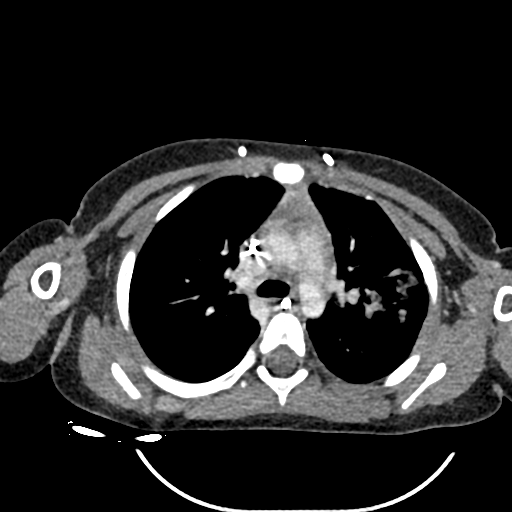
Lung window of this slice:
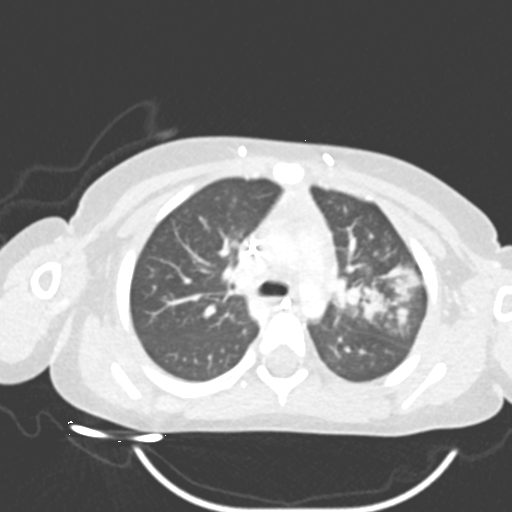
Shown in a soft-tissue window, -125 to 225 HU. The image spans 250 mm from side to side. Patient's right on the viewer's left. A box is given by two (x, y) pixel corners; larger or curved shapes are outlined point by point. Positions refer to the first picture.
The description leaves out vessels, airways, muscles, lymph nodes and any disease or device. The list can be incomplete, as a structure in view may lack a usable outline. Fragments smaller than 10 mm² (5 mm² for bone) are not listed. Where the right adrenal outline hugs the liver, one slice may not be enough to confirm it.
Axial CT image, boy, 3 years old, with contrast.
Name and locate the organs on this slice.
The vertebral canal is at outline (281, 348) (289, 350) (295, 358) (293, 370) (286, 375) (274, 374) (270, 370) (268, 364) (270, 355) (274, 351). The right lung is at outline (233, 176) (246, 180) (267, 178) (275, 184) (275, 202) (261, 222) (240, 243) (230, 243) (226, 237) (219, 251) (221, 256) (227, 256) (232, 247) (236, 248) (236, 261) (221, 274) (228, 286) (225, 296) (244, 297) (249, 315) (259, 330) (243, 356) (230, 369) (206, 381) (187, 381) (165, 371) (144, 350) (130, 315) (132, 275) (140, 252) (163, 218) (207, 184) with a hole (196, 293) (201, 295) (196, 300) (173, 305) (168, 303) with a hole (209, 305) (216, 310) (206, 317) (203, 312); area 45.7 cm². Left lung at outline (314, 184) (374, 202) (411, 252) (427, 292) (425, 316) (409, 353) (392, 371) (371, 381) (352, 382) (332, 372) (318, 356) (308, 332) (308, 322) (317, 320) (331, 300) (340, 308) (361, 305) (368, 319) (386, 308) (382, 296) (374, 288) (347, 287) (346, 281) (338, 276) (332, 234) (310, 193) with a hole (396, 267) (412, 271) (419, 280) (408, 289) (408, 296) (403, 300) (395, 291) (393, 280) (386, 276); area 32.9 cm². Thymus at (279, 190)-(298, 204). The esophagus is at outline (287, 296) (295, 296) (299, 299) (300, 303) (296, 311) (289, 313) (280, 313) (269, 309) (267, 305) (272, 299); area 1.1 cm². Bone at outline (49, 262) (56, 263) (59, 266) (59, 282) (55, 292) (50, 297) (42, 298) (39, 297) (32, 289) (32, 277) (38, 268); (112, 364)-(139, 398); outline (130, 252) (134, 256) (134, 261) (127, 296) (127, 322) (126, 324) (124, 324) (120, 317) (118, 309) (116, 286) (122, 262) (127, 254); outline (249, 352) (253, 354) (252, 363) (231, 385) (205, 395) (194, 397) (183, 397) (177, 395) (159, 386) (146, 373) (146, 369) (151, 369) (179, 382) (200, 384) (226, 374) (237, 366); outline (186, 188) (190, 188) (190, 191) (187, 196) (163, 216) (158, 217) (158, 213) (160, 210) (173, 197); outline (260, 367) (263, 367) (274, 378) (289, 378) (300, 370) (304, 370) (306, 375) (287, 393) (284, 401) (282, 402) (280, 401) (276, 392) (260, 377) (258, 373) (258, 369); outline (281, 313) (291, 314) (299, 322) (303, 334) (304, 345) (304, 352) (301, 355) (299, 355) (285, 343) (280, 343) (266, 352) (263, 352) (260, 347) (264, 332) (269, 323) (275, 316); outline (278, 164) (297, 165) (300, 167) (303, 173) (301, 178) (292, 183) (282, 182) (278, 180) (274, 175) (274, 168); outline (413, 356) (416, 356) (418, 360) (411, 372) (399, 382) (389, 385) (387, 383) (389, 376) (404, 362); outline (438, 364) (443, 364) (445, 367) (445, 372) (443, 375) (439, 379) (428, 385) (406, 407) (404, 407) (403, 404) (405, 401) (419, 388) (433, 368); outline (413, 241) (415, 241) (423, 249) (431, 261) (437, 284) (435, 296) (431, 294) (424, 278) (422, 269) (413, 252) (411, 246) (411, 243); outline (504, 286) (510, 286) (511, 291) (511, 314) (510, 320) (506, 321) (499, 319) (494, 314) (494, 303) (497, 294) (499, 290). The body surface (skin) is at outline (192, 138) (249, 138) (371, 152) (422, 170) (474, 206) (497, 236) (511, 247) (510, 402) (473, 423) (397, 435) (276, 429) (157, 433) (141, 431) (77, 407) (52, 382) (49, 367) (44, 367) (32, 377) (1, 383) (1, 245) (39, 222) (71, 214) (98, 180) (123, 162) (157, 146).